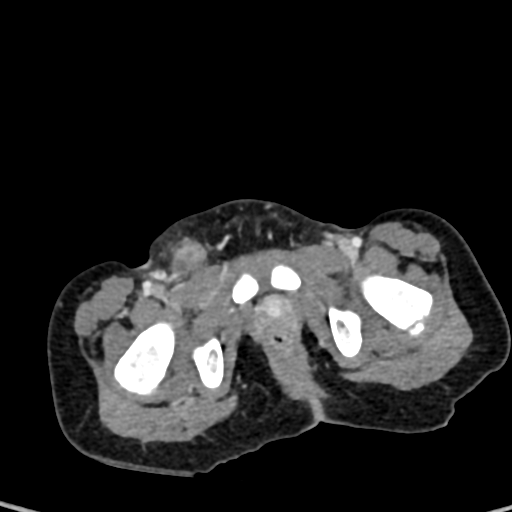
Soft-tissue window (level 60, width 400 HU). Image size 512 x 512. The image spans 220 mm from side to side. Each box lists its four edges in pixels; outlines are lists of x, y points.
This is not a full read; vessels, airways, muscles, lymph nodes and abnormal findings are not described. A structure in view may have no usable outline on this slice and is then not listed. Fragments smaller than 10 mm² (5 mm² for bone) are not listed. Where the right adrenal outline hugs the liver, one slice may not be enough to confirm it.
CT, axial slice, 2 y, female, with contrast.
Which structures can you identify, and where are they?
[{"structure": "right proximal femur", "location": ["outline (163, 320) (170, 321) (175, 325) (174, 351) (165, 376) (157, 388) (148, 395) (132, 392) (123, 387) (114, 377) (116, 364) (140, 333)"]},
{"structure": "rectum", "location": ["left=261, top=327, right=295, bottom=356"]},
{"structure": "left proximal femur", "location": ["outline (372, 273) (397, 278) (413, 284) (431, 295) (433, 306) (424, 330) (415, 335) (408, 335) (401, 327) (386, 319) (367, 302) (360, 289) (360, 282) (364, 276)"]},
{"structure": "other bones", "location": ["left=193, top=338, right=223, bottom=388", "left=232, top=275, right=258, bottom=303", "left=271, top=265, right=300, bottom=290", "left=329, top=308, right=361, bottom=357"]},
{"structure": "outer skin contour", "location": ["outline (240, 199) (275, 202) (339, 225) (360, 224) (395, 209) (418, 209) (442, 218) (467, 243) (510, 316) (510, 360) (475, 387) (442, 425) (428, 431) (404, 433) (323, 425) (270, 443) (204, 473) (189, 476) (123, 469) (90, 459) (65, 436) (52, 399) (47, 332) (58, 296) (84, 270) (105, 262) (135, 262) (173, 223) (212, 206)"]}]